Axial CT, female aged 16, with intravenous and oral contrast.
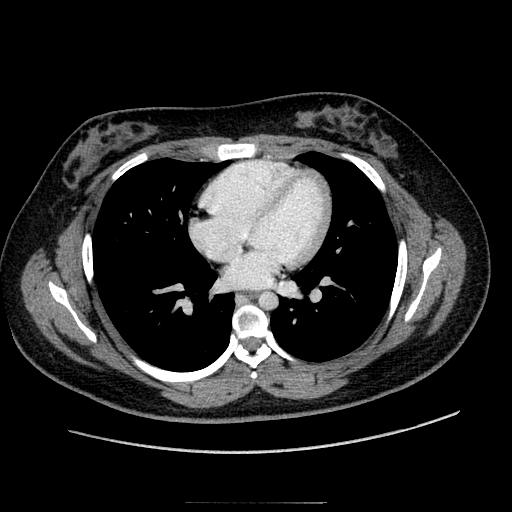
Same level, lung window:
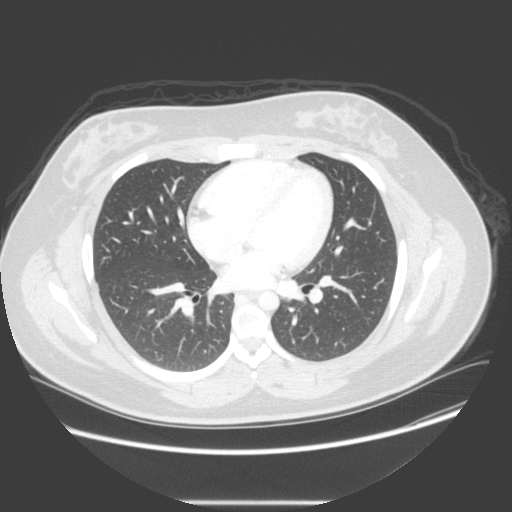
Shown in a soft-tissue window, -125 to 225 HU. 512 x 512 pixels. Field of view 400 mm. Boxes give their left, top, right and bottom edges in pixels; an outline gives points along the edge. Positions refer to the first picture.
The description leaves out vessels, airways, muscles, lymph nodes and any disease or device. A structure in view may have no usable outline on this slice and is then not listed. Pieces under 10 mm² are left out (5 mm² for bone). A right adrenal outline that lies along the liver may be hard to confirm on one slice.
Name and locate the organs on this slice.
Right breast: outline (168, 106) (182, 106) (195, 111) (202, 119) (201, 130) (194, 135) (151, 143) (126, 153) (107, 165) (59, 209) (50, 210) (41, 204) (37, 191) (40, 178) (58, 149) (82, 123) (117, 110); area 45.9 cm²
Right lung: outline (162, 158) (223, 164) (193, 194) (186, 214) (177, 209) (179, 224) (186, 226) (191, 245) (216, 276) (206, 292) (207, 303) (210, 304) (217, 294) (233, 296) (227, 346) (210, 363) (190, 371) (166, 369) (142, 357) (113, 323) (94, 278) (92, 239) (108, 191) (131, 168) with a hole (175, 179) (178, 181) (173, 193) (171, 187) with a hole (176, 281) (186, 288) (181, 294) (170, 292) (156, 296) (150, 291) with a hole (183, 294) (189, 295) (194, 302) (193, 318) (185, 316) (179, 309) (169, 314) (175, 300); area 122.4 cm²
Heart: outline (248, 158) (282, 159) (303, 164) (318, 172) (328, 185) (331, 211) (325, 237) (311, 259) (292, 273) (271, 278) (235, 275) (211, 263) (190, 238) (190, 210) (202, 186) (223, 167); area 84.9 cm²
Vertebral canal: left=243, top=337, right=260, bottom=351
Esophagus: left=243, top=290, right=259, bottom=298
Left breast: outline (314, 92) (349, 93) (383, 107) (407, 125) (420, 140) (419, 162) (413, 168) (403, 170) (346, 143) (281, 131) (264, 124) (262, 111) (269, 101) (290, 94); area 43.5 cm²
Left lung: outline (308, 152) (348, 162) (369, 179) (383, 201) (397, 248) (393, 285) (379, 322) (355, 348) (323, 361) (310, 361) (288, 352) (277, 341) (270, 324) (282, 300) (303, 300) (307, 297) (316, 304) (326, 286) (347, 292) (356, 301) (348, 289) (329, 275) (324, 275) (308, 293) (303, 293) (294, 279) (322, 247) (332, 221) (333, 198) (328, 180) (322, 172) (298, 157) with a hole (350, 218) (360, 227) (347, 228) (345, 224) with a hole (340, 245) (342, 250) (336, 254) (334, 251); area 88.8 cm²
Bone: outline (50, 282) (65, 291) (70, 307) (75, 312) (81, 323) (94, 334) (94, 341) (91, 340) (81, 329) (67, 307) (57, 301) (52, 295) (49, 286); left=82, top=236, right=92, bottom=279; outline (141, 154) (145, 154) (146, 158) (131, 166) (116, 178) (113, 177) (114, 173) (121, 166); outline (248, 306) (255, 307) (262, 311) (267, 319) (266, 329) (271, 333) (274, 342) (288, 356) (287, 357) (280, 355) (271, 347) (269, 349) (269, 355) (261, 360) (255, 367) (252, 367) (239, 359) (232, 352) (228, 358) (211, 373) (198, 379) (188, 381) (162, 380) (149, 373) (138, 364) (138, 362) (142, 362) (152, 368) (168, 372) (195, 372) (215, 362) (229, 346) (232, 335) (237, 340) (237, 344) (247, 351) (248, 356) (256, 356) (258, 349) (262, 345) (268, 344) (266, 337) (264, 335) (240, 337) (239, 332) (233, 326) (233, 320) (236, 314) (237, 326) (241, 332) (256, 330) (259, 327) (259, 317) (251, 310) (245, 309); left=218, top=144, right=254, bottom=159; left=251, top=372, right=256, bottom=378; outline (343, 154) (353, 156) (366, 162) (379, 176) (383, 184) (383, 189) (376, 185) (355, 163) (345, 157); outline (402, 242) (405, 245) (407, 254) (406, 275) (397, 304) (393, 312) (390, 314) (392, 308) (392, 291) (394, 288) (398, 268) (400, 244); outline (438, 248) (441, 251) (440, 258) (436, 266) (427, 277) (425, 288) (422, 292) (422, 295) (414, 312) (408, 319) (406, 319) (406, 313) (418, 296) (424, 280) (424, 262) (433, 255)
Body surface (skin): outline (303, 92) (352, 94) (381, 106) (429, 146) (473, 203) (489, 247) (489, 288) (471, 332) (445, 363) (404, 389) (348, 409) (248, 423) (177, 423) (113, 409) (57, 383) (26, 359) (14, 338) (2, 296) (1, 246) (46, 166) (81, 124) (94, 116) (129, 108) (229, 106)